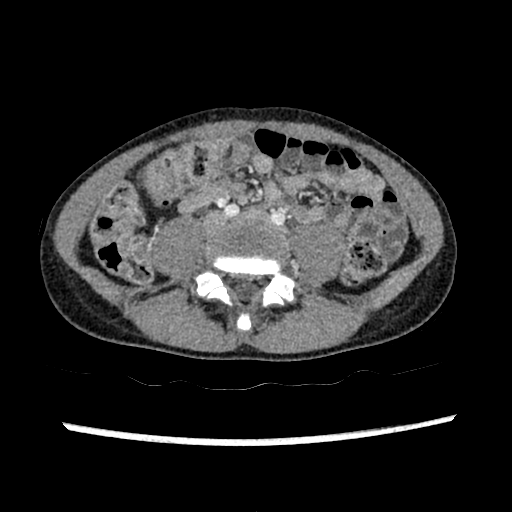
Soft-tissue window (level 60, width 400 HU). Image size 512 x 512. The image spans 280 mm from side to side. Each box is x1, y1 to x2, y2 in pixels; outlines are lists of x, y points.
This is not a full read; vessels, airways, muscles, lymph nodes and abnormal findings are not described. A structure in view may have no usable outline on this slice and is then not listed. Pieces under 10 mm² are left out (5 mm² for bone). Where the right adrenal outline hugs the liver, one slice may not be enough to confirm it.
Pediatric CT, axial slice, girl, 10 years old, contrast-enhanced.
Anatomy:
Small bowel at outline [260, 127, 331, 142, 360, 153, 368, 166, 391, 186, 405, 210, 409, 237, 403, 256, 391, 263, 373, 238, 362, 234, 347, 235, 324, 222, 293, 221, 279, 206, 272, 206, 257, 216, 249, 216, 231, 198, 217, 199, 194, 211, 179, 210, 176, 201, 170, 197, 164, 197, 154, 205, 138, 179, 137, 171, 143, 164, 166, 148, 186, 142, 185, 175, 194, 185, 201, 186, 209, 180, 213, 163, 232, 147, 231, 139]; area 53.1 cm². Large bowel: outline [123, 178, 134, 185, 139, 205, 147, 220, 144, 225, 134, 229, 136, 234, 144, 236, 147, 240, 146, 253, 154, 276, 147, 285, 121, 279, 103, 270, 96, 261, 88, 233, 88, 226, 99, 203]; x1=158 y1=199 x2=173 y2=209; outline [198, 139, 222, 139, 229, 144, 227, 150, 221, 156, 215, 158, 211, 162, 209, 175, 204, 183, 193, 182, 186, 171, 187, 156, 190, 143]; outline [356, 236, 369, 238, 377, 245, 379, 252, 387, 263, 388, 269, 379, 277, 371, 278, 354, 287, 347, 287, 340, 282, 339, 273, 346, 244, 351, 237]; area 23.7 cm². Bone at outline [206, 272, 216, 274, 220, 278, 222, 284, 226, 289, 230, 304, 226, 303, 219, 298, 208, 297, 206, 294, 200, 295, 198, 293, 198, 283, 196, 278, 199, 275]; outline [219, 257, 258, 257, 263, 260, 274, 260, 279, 266, 278, 272, 293, 281, 293, 298, 288, 300, 283, 297, 282, 304, 273, 302, 264, 305, 263, 293, 274, 275, 272, 273, 250, 274, 226, 271, 214, 265]; x1=237 y1=314 x2=250 y2=329. The body surface (skin) is at outline [269, 106, 302, 108, 345, 122, 401, 156, 434, 186, 453, 224, 457, 259, 451, 288, 433, 316, 415, 330, 392, 341, 301, 361, 186, 357, 105, 341, 70, 324, 52, 303, 40, 267, 44, 224, 66, 187, 112, 150, 166, 121, 214, 107].